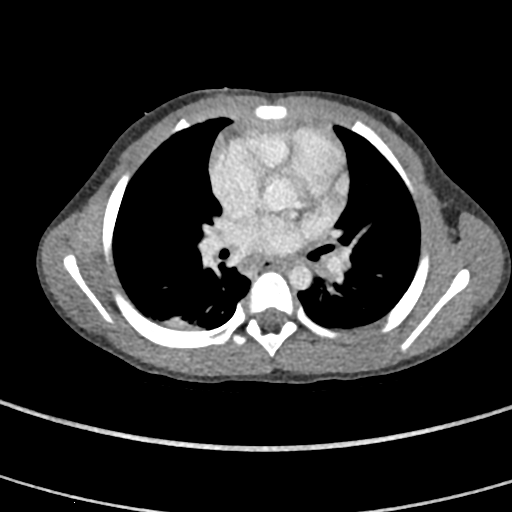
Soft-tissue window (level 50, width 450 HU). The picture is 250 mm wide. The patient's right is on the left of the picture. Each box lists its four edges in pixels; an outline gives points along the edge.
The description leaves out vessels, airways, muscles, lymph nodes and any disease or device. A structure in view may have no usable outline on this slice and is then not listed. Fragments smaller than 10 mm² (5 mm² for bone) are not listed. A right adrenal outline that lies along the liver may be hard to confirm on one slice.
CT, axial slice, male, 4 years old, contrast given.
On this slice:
Right lung: outline (221, 118) (228, 122) (216, 133) (207, 156) (209, 190) (220, 210) (199, 224) (201, 233) (195, 249) (201, 271) (211, 271) (215, 275) (219, 284) (211, 286) (218, 292) (226, 290) (222, 282) (223, 267) (234, 269) (247, 279) (247, 290) (236, 301) (231, 316) (214, 327) (202, 324) (199, 316) (190, 313) (154, 317) (151, 313) (146, 314) (132, 300) (116, 266) (114, 229) (122, 199) (142, 165) (167, 140) (197, 124)
Heart: outline (287, 128) (311, 130) (341, 150) (348, 174) (345, 202) (330, 228) (309, 245) (285, 255) (255, 255) (244, 245) (214, 194) (212, 171) (220, 155) (235, 139) (246, 134)
Esophagus: left=257, top=258, right=290, bottom=270
Vertebral canal: left=261, top=309, right=281, bottom=330
Left lung: outline (338, 128) (344, 128) (368, 142) (401, 179) (415, 209) (419, 250) (409, 284) (382, 315) (355, 325) (328, 326) (315, 321) (306, 312) (299, 294) (317, 284) (317, 300) (321, 304) (324, 303) (324, 294) (330, 298) (345, 299) (340, 289) (354, 267) (354, 249) (376, 221) (374, 216) (351, 236) (346, 234) (344, 227) (338, 226) (350, 199) (352, 181) (348, 154) (337, 133) with a hole (379, 267) (390, 272) (386, 275) (389, 282) (374, 275)
Bone: outline (68, 255) (72, 255) (75, 258) (75, 262) (81, 278) (108, 314) (111, 321) (108, 321) (104, 318) (93, 302) (66, 269) (64, 265) (64, 258); outline (125, 175) (127, 176) (127, 181) (117, 210) (111, 233) (110, 243) (106, 254) (102, 238) (105, 209) (114, 188) (121, 178); outline (116, 295) (119, 295) (147, 320) (173, 330) (213, 330) (226, 323) (234, 315) (238, 304) (242, 308) (244, 318) (223, 343) (191, 348) (163, 346) (142, 335) (126, 319) (117, 303); left=174, top=119, right=188, bottom=130; outline (252, 319) (256, 321) (260, 331) (259, 332) (262, 336) (270, 333) (276, 335) (279, 334) (286, 322) (292, 322) (296, 328) (275, 350) (273, 355) (270, 355) (268, 351) (253, 336) (248, 333) (246, 328); left=250, top=272, right=292, bottom=313; left=255, top=105, right=286, bottom=119; outline (300, 307) (303, 314) (312, 323) (335, 335) (329, 337) (320, 335) (313, 331) (299, 319) (298, 310); outline (358, 121) (369, 128) (387, 146) (401, 166) (409, 181) (411, 188) (391, 162) (367, 138) (352, 129) (352, 127); outline (426, 256) (428, 262) (427, 272) (421, 293) (416, 302) (407, 315) (395, 327) (387, 331) (383, 331) (388, 322) (390, 313) (409, 288) (416, 275) (421, 261); outline (463, 269) (466, 269) (469, 273) (469, 279) (465, 287) (452, 296) (438, 310) (428, 324) (413, 341) (405, 349) (402, 349) (402, 344) (447, 291) (459, 271)
Body surface (skin): outline (213, 88) (326, 91) (369, 102) (400, 117) (510, 243) (510, 288) (488, 314) (450, 348) (408, 369) (363, 379) (299, 385) (179, 381) (142, 371) (81, 336) (57, 313) (40, 283) (36, 259) (44, 232) (115, 141) (134, 122) (178, 96)